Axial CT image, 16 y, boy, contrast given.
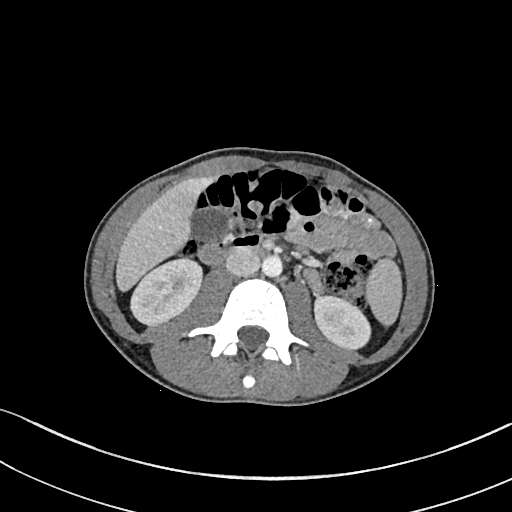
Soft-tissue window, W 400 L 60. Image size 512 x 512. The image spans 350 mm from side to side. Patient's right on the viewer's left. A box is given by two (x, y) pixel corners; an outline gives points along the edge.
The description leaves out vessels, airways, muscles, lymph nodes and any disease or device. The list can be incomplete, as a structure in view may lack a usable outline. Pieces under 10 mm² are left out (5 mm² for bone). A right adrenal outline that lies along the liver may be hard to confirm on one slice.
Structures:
| Label | Position |
|---|---|
| Liver | outline (209, 175) (216, 177) (195, 196) (187, 220) (188, 235) (184, 244) (145, 272) (127, 290) (121, 290) (116, 277) (118, 257) (126, 236) (138, 218) (152, 203) (180, 182) |
| Right kidney | outline (181, 258) (195, 261) (202, 270) (201, 285) (191, 302) (179, 314) (164, 323) (149, 326) (137, 320) (130, 309) (130, 300) (138, 283) (158, 266) |
| Large bowel | outline (189, 238) (193, 238) (198, 243) (195, 251) (195, 258) (174, 255); outline (261, 167) (288, 169) (304, 175) (310, 182) (293, 196) (276, 201) (258, 227) (237, 235) (231, 232) (231, 216) (224, 208) (211, 205) (194, 208) (198, 194) (218, 177); (324, 253)-(372, 310) |
| Gallbladder | (189, 207)-(230, 242) |
| Duodenum | outline (253, 230) (257, 230) (261, 236) (261, 243) (257, 249) (252, 250) (244, 247) (237, 247) (231, 249) (218, 262) (211, 265) (203, 263) (200, 260) (198, 252) (203, 244) (220, 243) |
| Small bowel | outline (313, 184) (335, 185) (359, 198) (366, 210) (379, 220) (381, 229) (392, 238) (397, 254) (374, 260) (366, 252) (358, 251) (347, 264) (337, 258) (326, 260) (327, 251) (318, 253) (279, 235) (265, 236) (260, 225) (271, 214) (274, 205); (301, 266)-(325, 295) |
| Left kidney | (314, 296)-(371, 349) |
| Spleen | (366, 258)-(401, 325) |
| Bone | outline (253, 279) (263, 280) (279, 291) (287, 314) (289, 332) (306, 343) (304, 345) (293, 341) (289, 344) (287, 350) (291, 361) (288, 364) (279, 358) (272, 360) (263, 356) (268, 347) (266, 342) (269, 332) (259, 325) (247, 324) (237, 330) (238, 340) (235, 343) (234, 354) (221, 352) (213, 356) (211, 354) (215, 343) (213, 334) (199, 333) (193, 336) (188, 334) (196, 328) (205, 328) (217, 323) (233, 289) (242, 282); (243, 376)-(254, 387) |
| Body surface (skin) | outline (233, 147) (310, 152) (331, 158) (392, 197) (419, 229) (433, 267) (433, 303) (429, 319) (406, 355) (376, 379) (342, 395) (305, 405) (203, 401) (177, 393) (142, 373) (98, 327) (86, 301) (84, 266) (90, 241) (104, 215) (119, 198) (146, 178) (199, 154) |